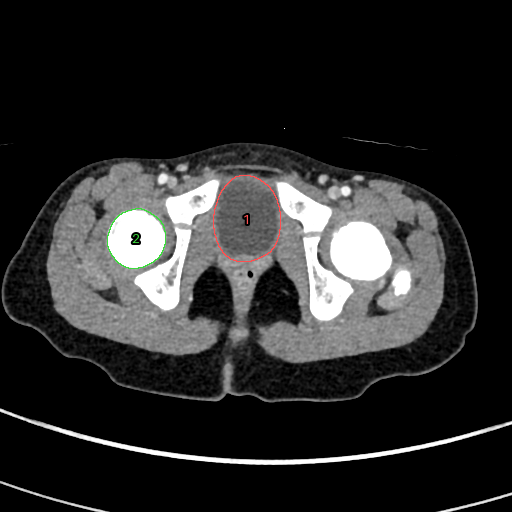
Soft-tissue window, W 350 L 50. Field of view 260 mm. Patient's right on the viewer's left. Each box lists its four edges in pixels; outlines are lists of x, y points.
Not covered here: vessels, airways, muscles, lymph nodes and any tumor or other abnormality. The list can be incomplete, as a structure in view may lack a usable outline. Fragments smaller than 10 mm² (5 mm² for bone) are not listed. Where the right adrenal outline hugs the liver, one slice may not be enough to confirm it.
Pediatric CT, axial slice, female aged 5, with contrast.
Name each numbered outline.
1: urinary bladder
2: right proximal femur
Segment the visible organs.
Right proximal femur at outline (135, 208) (144, 209) (161, 221) (165, 231) (165, 244) (161, 254) (153, 262) (143, 267) (128, 268) (118, 263) (111, 255) (107, 246) (107, 235) (112, 222) (119, 214). Urinary bladder: outline (239, 175) (254, 176) (267, 184) (277, 199) (280, 211) (280, 229) (274, 247) (267, 254) (251, 261) (236, 261) (226, 256) (218, 246) (213, 228) (213, 214) (218, 196) (224, 186). Rectum: left=230, top=266, right=257, bottom=311. The left proximal femur is at outline (351, 221) (372, 223) (385, 239) (391, 253) (391, 264) (387, 271) (377, 279) (370, 281) (350, 279) (342, 275) (332, 263) (330, 257) (332, 234) (340, 226); left=391, top=269, right=411, bottom=296. Other bones: outline (177, 227) (180, 229) (188, 229) (190, 231) (190, 236) (180, 275) (178, 302) (174, 307) (165, 310) (151, 301) (134, 280) (138, 275) (163, 264) (172, 257) (176, 248) (177, 236) (175, 229); outline (211, 180) (216, 180) (218, 182) (215, 198) (211, 207) (202, 213) (196, 214) (192, 218) (190, 224) (183, 222) (174, 223) (167, 211) (166, 200) (170, 197) (179, 196) (193, 190); outline (279, 182) (289, 184) (304, 195) (330, 209) (331, 214) (321, 231) (305, 232) (303, 230) (303, 224) (298, 219) (292, 218) (284, 211) (280, 203) (277, 188); outline (316, 236) (319, 237) (316, 251) (318, 263) (324, 269) (346, 281) (353, 290) (343, 303) (340, 312) (328, 320) (318, 319) (311, 312) (309, 305) (310, 286) (303, 239) (305, 237). Skin surface: outline (237, 142) (280, 146) (336, 166) (388, 174) (417, 184) (441, 199) (463, 230) (477, 287) (475, 322) (457, 354) (432, 371) (386, 379) (361, 395) (344, 401) (273, 403) (247, 397) (197, 401) (123, 387) (93, 365) (59, 352) (38, 333) (1, 310) (1, 270) (46, 200) (72, 173) (109, 158) (166, 158).